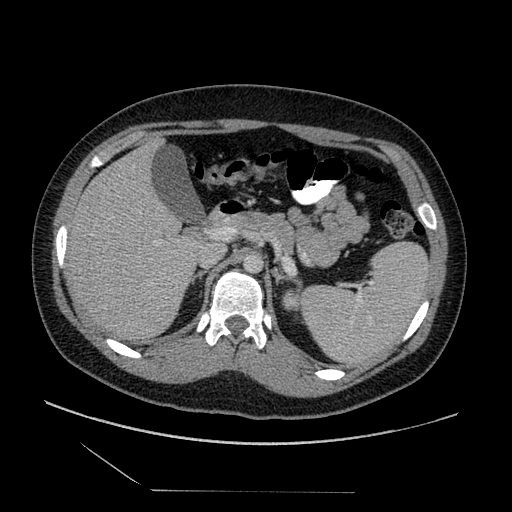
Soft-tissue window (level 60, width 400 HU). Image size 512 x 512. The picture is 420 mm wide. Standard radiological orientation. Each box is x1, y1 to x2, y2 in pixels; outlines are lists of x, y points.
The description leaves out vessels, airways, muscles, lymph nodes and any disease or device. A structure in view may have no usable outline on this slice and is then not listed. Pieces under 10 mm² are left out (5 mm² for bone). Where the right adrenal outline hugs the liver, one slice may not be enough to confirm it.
Transverse CT slice, 15-year-old boy, with intravenous and oral contrast.
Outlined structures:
The spinal canal is at outline [236, 315, 242, 316, 246, 321, 245, 329, 237, 334, 231, 332, 226, 326, 228, 318]. The liver is at outline [159, 137, 164, 142, 151, 156, 149, 186, 168, 212, 195, 228, 205, 241, 197, 252, 195, 269, 171, 324, 151, 338, 123, 339, 102, 328, 83, 308, 72, 290, 65, 266, 68, 226, 79, 197, 99, 173, 137, 147]. Gallbladder: outline [167, 143, 177, 145, 183, 152, 187, 176, 205, 213, 205, 219, 199, 223, 189, 223, 175, 215, 159, 198, 152, 186, 151, 170, 154, 157, 157, 151]. Spleen at outline [399, 241, 419, 245, 427, 258, 425, 288, 411, 320, 392, 344, 371, 358, 354, 365, 335, 361, 322, 351, 308, 329, 300, 305, 303, 288, 325, 285, 357, 292, 370, 287, 374, 282, 368, 262, 370, 256]. The pancreas is at outline [246, 211, 260, 211, 280, 214, 284, 216, 290, 222, 292, 227, 291, 253, 285, 253, 276, 236, 266, 229, 248, 225, 225, 223, 227, 219, 235, 214]. The duodenum is at outline [228, 198, 237, 198, 244, 202, 249, 208, 232, 213, 223, 219, 214, 220, 210, 215, 210, 211, 219, 202]. The small intestine is at outline [290, 147, 313, 147, 323, 159, 333, 156, 347, 158, 350, 174, 345, 189, 361, 191, 366, 198, 371, 231, 358, 243, 347, 246, 330, 269, 314, 270, 298, 264, 295, 225, 288, 214, 293, 199, 286, 186, 285, 173, 291, 156]. The large intestine is at outline [278, 148, 285, 148, 288, 151, 288, 157, 278, 167, 270, 170, 262, 182, 255, 183, 252, 177, 247, 181, 239, 183, 237, 186, 229, 183, 204, 185, 196, 180, 191, 172, 196, 159, 202, 160, 206, 167, 211, 163, 216, 163, 221, 166, 232, 158, 249, 158, 262, 152]; outline [355, 163, 362, 163, 368, 166, 380, 167, 385, 174, 384, 180, 380, 184, 376, 184, 357, 175, 352, 171, 352, 165]; outline [387, 199, 397, 200, 404, 210, 407, 210, 417, 220, 419, 220, 425, 228, 426, 235, 421, 238, 414, 235, 410, 231, 398, 239, 391, 237, 388, 234, 388, 227, 380, 220, 377, 211, 380, 203]. The right adrenal gland is at outline [203, 269, 206, 272, 201, 277, 201, 296, 198, 299, 199, 280, 197, 278, 195, 280, 195, 284, 191, 284, 191, 279, 199, 271]. The left adrenal gland is at outline [273, 267, 275, 267, 280, 275, 294, 276, 299, 279, 302, 283, 301, 287, 297, 289, 290, 282, 282, 281, 279, 283, 275, 299, 275, 279, 269, 272, 269, 270]. Left kidney at outline [290, 289, 293, 290, 297, 295, 298, 303, 294, 310, 287, 309, 283, 305, 284, 297, 288, 290]. Bones: outline [61, 227, 64, 227, 66, 230, 66, 248, 63, 255, 63, 261, 60, 264, 56, 249, 56, 237]; x1=92 y1=157 x2=101 y2=166; outline [109, 339, 119, 342, 137, 352, 139, 354, 139, 357, 126, 356, 115, 351, 109, 346, 107, 342, 107, 340]; outline [230, 272, 249, 276, 259, 286, 262, 317, 267, 315, 271, 321, 268, 327, 264, 320, 261, 320, 261, 328, 265, 334, 265, 343, 262, 347, 257, 345, 252, 336, 246, 337, 244, 335, 243, 332, 250, 323, 240, 313, 232, 314, 224, 320, 224, 325, 229, 333, 220, 335, 212, 345, 206, 340, 206, 332, 210, 328, 210, 321, 208, 320, 204, 327, 198, 331, 201, 317, 206, 313, 210, 314, 214, 299, 213, 292, 218, 281]; outline [326, 369, 339, 370, 343, 372, 343, 375, 337, 379, 328, 380, 321, 378, 316, 374, 316, 372, 319, 370]; outline [425, 302, 427, 302, 426, 314, 416, 329, 409, 336, 404, 338, 414, 316, 420, 306]; outline [424, 202, 432, 209, 435, 214, 434, 228, 428, 227, 424, 223, 416, 209, 420, 204]. Skin surface at outline [217, 84, 283, 86, 354, 100, 386, 112, 406, 124, 434, 155, 459, 211, 465, 235, 467, 268, 461, 306, 451, 335, 433, 365, 408, 387, 360, 409, 321, 419, 252, 421, 211, 412, 185, 413, 138, 401, 86, 375, 69, 363, 54, 346, 34, 294, 32, 236, 40, 202, 56, 169, 83, 136, 119, 110, 159, 94].